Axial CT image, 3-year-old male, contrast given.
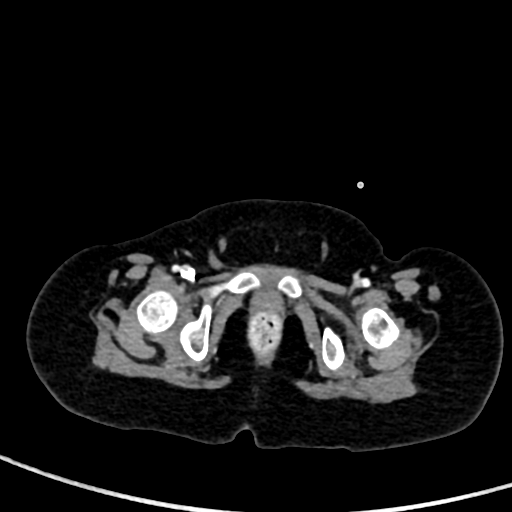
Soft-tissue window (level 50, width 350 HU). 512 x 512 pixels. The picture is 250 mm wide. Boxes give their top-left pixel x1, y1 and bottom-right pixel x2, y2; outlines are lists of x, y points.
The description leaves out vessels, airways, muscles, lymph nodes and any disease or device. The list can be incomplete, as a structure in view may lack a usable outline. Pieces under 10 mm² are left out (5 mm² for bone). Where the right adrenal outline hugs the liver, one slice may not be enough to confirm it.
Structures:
- Rectum: outline [266, 311, 274, 312, 280, 317, 282, 321, 281, 336, 279, 343, 274, 350, 270, 352, 259, 352, 252, 347, 248, 339, 248, 324, 255, 314]
- Prostate: outline [261, 288, 272, 288, 281, 295, 285, 307, 285, 313, 283, 316, 272, 310, 262, 310, 252, 315, 250, 314, 250, 301, 254, 292, 257, 289]
- Right proximal femur: outline [157, 290, 166, 290, 174, 298, 178, 311, 175, 321, 170, 327, 159, 333, 150, 333, 140, 325, 137, 318, 136, 309, 139, 303, 147, 295]
- Left proximal femur: outline [374, 307, 383, 309, 392, 319, 398, 330, 398, 336, 394, 342, 382, 349, 376, 348, 369, 344, 364, 338, 361, 329, 361, 319, 363, 314, 370, 308]
- Other bones: outline [206, 305, 209, 306, 211, 311, 207, 334, 207, 351, 202, 359, 195, 360, 183, 348, 180, 341, 180, 334, 188, 323, 194, 322, 200, 317, 202, 310]; outline [243, 273, 250, 273, 254, 275, 259, 283, 257, 285, 249, 287, 242, 292, 234, 292, 227, 287, 224, 287, 236, 276]; x1=278 y1=276 x2=301 y2=296; outline [326, 328, 328, 328, 339, 339, 343, 349, 343, 360, 340, 365, 335, 369, 330, 368, 325, 363, 322, 356, 322, 340]
- Outer skin contour: outline [255, 198, 310, 201, 338, 208, 361, 221, 392, 253, 400, 254, 420, 247, 440, 248, 463, 258, 480, 274, 499, 310, 503, 351, 493, 389, 470, 424, 441, 439, 380, 451, 268, 449, 245, 437, 208, 445, 162, 433, 115, 429, 84, 419, 56, 401, 37, 376, 26, 345, 26, 328, 32, 305, 56, 268, 73, 254, 90, 246, 141, 236, 217, 204]